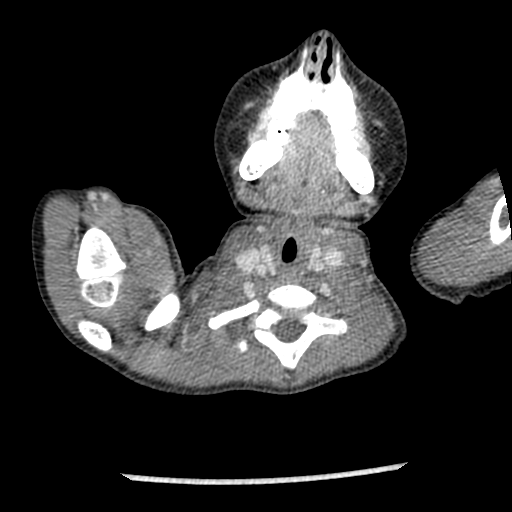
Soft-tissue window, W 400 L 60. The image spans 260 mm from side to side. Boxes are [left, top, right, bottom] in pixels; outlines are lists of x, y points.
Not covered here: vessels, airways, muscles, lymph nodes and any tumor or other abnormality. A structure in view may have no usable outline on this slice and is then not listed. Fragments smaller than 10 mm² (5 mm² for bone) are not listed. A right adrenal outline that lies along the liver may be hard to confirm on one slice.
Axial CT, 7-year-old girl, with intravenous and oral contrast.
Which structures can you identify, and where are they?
- Vertebral canal: [278, 319, 302, 340]
- Esophagus: [281, 262, 302, 280]
- Bone: outline 93,227 108,236 120,259 125,264 125,267 117,272 120,276 120,282 115,300 107,307 95,305 82,295 82,284 85,281 79,276 76,269 82,239 86,232; [78, 321, 111, 350]; outline 170,293 176,296 178,300 179,308 177,314 169,323 165,325 157,327 152,330 146,329 145,324 148,316 162,298; outline 253,300 256,300 259,304 257,311 230,320 216,329 213,329 208,325 210,318 215,317 225,311 245,305; outline 337,54 340,75 353,94 358,130 364,142 358,149 366,155 373,173 371,191 359,193 337,168 332,168 335,167 336,155 331,146 330,125 319,109 300,114 291,122 291,128 285,130 289,137 281,161 259,177 245,180 239,173 239,164 247,150 265,136 267,108 281,81 296,72 303,62 303,74 310,82 317,79 324,85 329,84 336,73; outline 267,309 273,310 281,316 270,325 268,330 278,340 284,343 294,342 300,337 307,327 307,324 302,318 304,314 310,312 321,317 343,320 347,327 342,333 322,334 315,338 300,356 296,365 291,368 283,365 275,353 259,341 254,334 257,329 255,319; [268, 284, 315, 308]; [489, 197, 510, 244]
- Body surface (skin): outline 316,35 325,35 335,41 359,67 382,85 395,100 403,118 407,143 405,167 397,185 367,229 374,267 405,322 405,335 396,352 369,371 297,393 234,391 182,395 140,385 75,346 48,312 36,280 31,229 34,212 43,196 58,188 107,188 155,214 169,230 186,262 200,261 216,247 234,217 214,149 216,121 226,95 246,72 286,54; outline 488,176 498,181 510,208 510,284 464,301 439,299 427,292 414,277 410,265 412,243 428,219